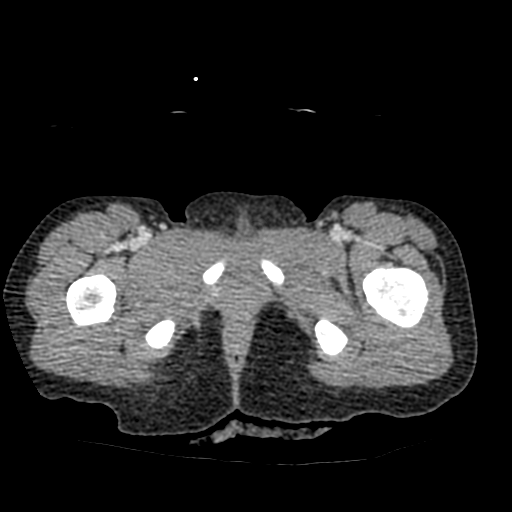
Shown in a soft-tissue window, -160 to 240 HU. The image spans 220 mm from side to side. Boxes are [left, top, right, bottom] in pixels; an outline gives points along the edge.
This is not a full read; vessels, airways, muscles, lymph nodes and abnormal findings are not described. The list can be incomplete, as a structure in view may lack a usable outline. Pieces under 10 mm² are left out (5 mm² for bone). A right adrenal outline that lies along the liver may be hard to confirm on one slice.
Transverse CT slice, 4 y, girl, IV and oral contrast given.
On this slice:
Right proximal femur: [66, 274, 116, 325]; 3.8 cm². Rectum at [221, 290, 257, 322]; 1.8 cm². The left proximal femur is at outline 377,268 406,269 418,275 424,291 424,301 419,316 412,325 396,323 379,314 369,304 364,292 363,280 367,274; 5.1 cm². Other bones at [146, 319, 174, 348]; [203, 262, 223, 284]; [262, 260, 283, 283]; [315, 319, 347, 355]. Skin surface at outline 222,191 279,196 306,210 317,210 343,196 394,198 417,203 434,213 449,229 459,247 471,293 477,349 474,368 465,386 442,405 415,416 369,414 301,436 246,434 215,441 135,435 124,430 107,410 98,405 52,397 43,392 23,361 1,301 1,284 18,251 41,220 59,205 85,196 135,196 152,200 171,211 179,211 201,196.